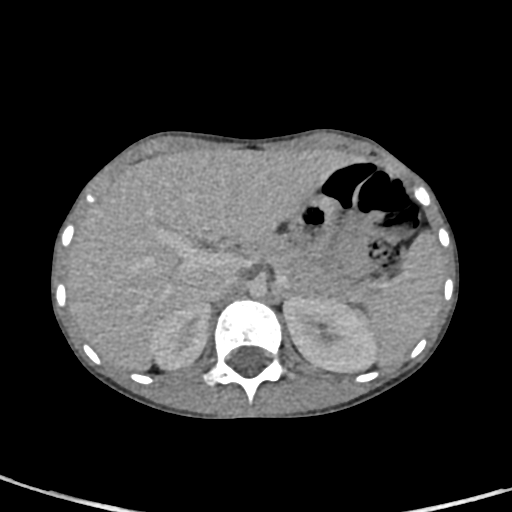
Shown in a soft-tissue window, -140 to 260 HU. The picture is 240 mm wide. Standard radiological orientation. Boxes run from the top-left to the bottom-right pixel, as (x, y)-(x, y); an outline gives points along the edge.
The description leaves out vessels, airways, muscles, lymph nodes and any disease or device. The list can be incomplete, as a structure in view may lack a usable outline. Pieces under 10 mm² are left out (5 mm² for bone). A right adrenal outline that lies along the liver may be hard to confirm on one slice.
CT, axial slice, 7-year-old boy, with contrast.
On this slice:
Liver: outline (312, 149) (338, 150) (361, 158) (330, 170) (295, 203) (288, 216) (269, 234) (255, 241) (225, 247) (177, 230) (160, 228) (155, 231) (155, 238) (169, 246) (181, 259) (175, 268) (179, 273) (228, 267) (238, 275) (233, 286) (221, 298) (185, 303) (168, 311) (154, 324) (148, 339) (151, 362) (147, 368) (135, 370) (111, 363) (91, 346) (68, 307) (69, 259) (78, 227) (118, 176) (136, 164) (177, 152) (291, 152)
Right kidney: outline (197, 302) (207, 302) (210, 305) (208, 334) (203, 349) (192, 362) (186, 365) (173, 369) (159, 367) (150, 350) (150, 338) (156, 324) (170, 312)
Spinal canal: (231, 346)-(264, 374)
Pancreas: outline (268, 236) (275, 236) (288, 242) (316, 264) (328, 277) (355, 286) (370, 288) (372, 290) (371, 297) (365, 303) (357, 304) (338, 297) (305, 293) (292, 289) (280, 264) (265, 255) (259, 247) (260, 242)
Left kidney: outline (291, 295) (332, 298) (358, 309) (369, 321) (376, 340) (377, 352) (371, 365) (361, 371) (346, 373) (325, 369) (308, 360) (294, 344) (286, 324) (283, 305)
Stomach: outline (308, 196) (318, 196) (332, 202) (339, 214) (330, 254) (323, 261) (315, 260) (304, 253) (295, 244) (290, 235) (289, 220) (292, 211) (301, 200)
Large intestine: outline (362, 160) (372, 161) (375, 164) (376, 169) (358, 188) (356, 193) (356, 204) (353, 209) (344, 210) (334, 201) (323, 197) (318, 193) (320, 184) (329, 173) (347, 164); (365, 234)-(403, 275)
Small intestine: outline (379, 169) (402, 180) (421, 209) (421, 225) (407, 239) (376, 232) (365, 236) (364, 258) (370, 275) (367, 281) (354, 283) (332, 277) (322, 266) (332, 253) (341, 215) (358, 208) (360, 188)
Spleen: outline (424, 232) (434, 236) (441, 251) (439, 307) (427, 330) (406, 354) (391, 365) (380, 368) (377, 364) (379, 344) (366, 305) (392, 285) (415, 240)
Skeleton: (56, 285)-(65, 305); (62, 226)-(73, 245); (84, 345)-(99, 363); (87, 195)-(93, 201); (131, 374)-(151, 384); outline (243, 300) (258, 302) (270, 309) (280, 328) (280, 340) (275, 353) (259, 345) (242, 344) (230, 350) (223, 359) (227, 366) (243, 378) (254, 378) (274, 360) (277, 361) (282, 370) (279, 377) (276, 380) (261, 381) (251, 400) (243, 386) (237, 382) (231, 381) (224, 384) (215, 381) (209, 384) (204, 379) (204, 375) (210, 372) (218, 362) (215, 337) (218, 319) (229, 305); (356, 372)-(377, 381); (411, 340)-(425, 357); (415, 187)-(429, 205); (439, 229)-(449, 246); (444, 279)-(452, 299)
Outer skin contour: outline (313, 129) (342, 130) (373, 141) (421, 178) (437, 199) (455, 240) (459, 284) (449, 324) (428, 359) (399, 383) (361, 403) (303, 417) (211, 419) (179, 415) (136, 401) (94, 376) (77, 358) (62, 333) (53, 310) (50, 289) (56, 237) (89, 180) (125, 148) (160, 132) (190, 131) (261, 138)